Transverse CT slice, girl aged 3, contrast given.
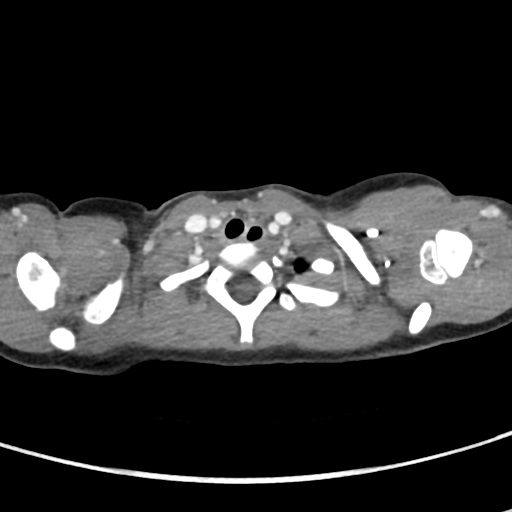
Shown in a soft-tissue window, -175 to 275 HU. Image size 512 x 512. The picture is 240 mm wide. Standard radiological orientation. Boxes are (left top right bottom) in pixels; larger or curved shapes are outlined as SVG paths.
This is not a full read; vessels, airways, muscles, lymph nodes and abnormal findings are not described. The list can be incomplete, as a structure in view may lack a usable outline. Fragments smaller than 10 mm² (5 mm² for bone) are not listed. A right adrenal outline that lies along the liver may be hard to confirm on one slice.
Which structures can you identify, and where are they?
- Esophagus: (245 222 265 243)
- Left lung: (293 258 308 272)
- Bones: (16 252 59 310); (50 328 74 349); outline M118 280H121V290L114 310L101 323H93L88 321L84 316V312L88 304L109 284H112Z; outline M205 261H207L208 267L203 273L197 277L188 279L169 291L162 288L161 282L170 275L185 271Z; outline M262 261L272 270L270 284L274 288L275 293L253 321L251 331L252 340L250 342H243L240 340L241 326L237 318L216 300L205 287L212 272L220 265L231 273L223 285L229 296L240 305H248L266 286L251 272Z; (220 243 256 265); (274 258 281 265); (280 294 295 309); (287 283 337 306); (312 258 333 274); outline M329 223L345 229L359 243L379 278V281L376 284L369 282L363 276L346 252L331 235L327 227V224Z; (409 302 431 333); (418 229 472 283)
- Skin surface: outline M399 172L428 176L456 192L510 201V325L413 353L343 363L222 366L154 361L111 374L90 375L36 368L1 358V193H32L61 204L93 197L158 204L187 192L266 184L330 192L373 176Z